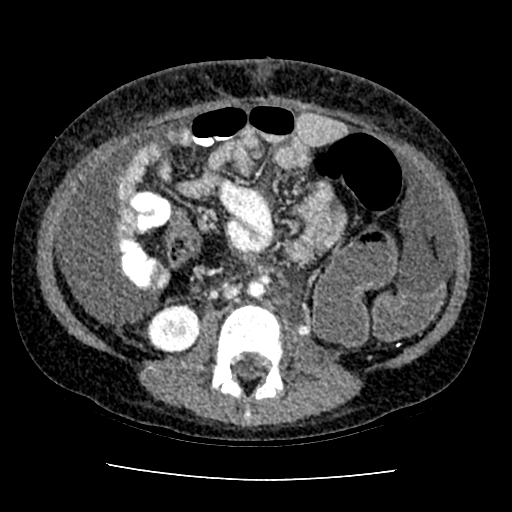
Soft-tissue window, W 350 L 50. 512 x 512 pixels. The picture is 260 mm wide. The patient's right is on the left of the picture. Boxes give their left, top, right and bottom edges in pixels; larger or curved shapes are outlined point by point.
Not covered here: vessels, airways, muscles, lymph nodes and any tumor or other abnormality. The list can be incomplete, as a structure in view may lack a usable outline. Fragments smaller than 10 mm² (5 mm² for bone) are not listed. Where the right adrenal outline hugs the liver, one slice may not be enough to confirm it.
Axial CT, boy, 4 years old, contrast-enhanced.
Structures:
Small bowel: outline (250, 104) (276, 104) (331, 116) (343, 120) (347, 131) (317, 148) (309, 163) (301, 169) (278, 170) (272, 163) (273, 144) (270, 142) (264, 145) (265, 155) (261, 163) (246, 179) (237, 173) (229, 160) (219, 167) (225, 178) (256, 190) (269, 206) (274, 238) (266, 252) (252, 258) (236, 254) (229, 246) (224, 222) (230, 215) (213, 192) (191, 200) (174, 190) (178, 182) (200, 176) (215, 143) (204, 147) (189, 142) (175, 147) (171, 157) (172, 178) (168, 183) (160, 180) (150, 163) (137, 190) (166, 196) (170, 203) (169, 215) (163, 225) (143, 232) (137, 239) (166, 267) (171, 279) (159, 295) (145, 293) (124, 275) (116, 239) (116, 196) (125, 167) (145, 145) (177, 128) (188, 117) (217, 106); outline (318, 179) (334, 186) (347, 211) (347, 227) (342, 236) (317, 262) (310, 267) (299, 268) (281, 256) (279, 245) (303, 233) (305, 224) (289, 216) (287, 211) (305, 193) (307, 185). Large bowel at left=162, top=205, right=202, bottom=271; left=183, top=144, right=202, bottom=167; outline (353, 130) (370, 131) (387, 141) (403, 168) (404, 186) (401, 196) (396, 205) (381, 216) (366, 210) (341, 182) (320, 178) (312, 169) (312, 160) (319, 150); outline (371, 222) (378, 224) (394, 239) (399, 259) (396, 276) (388, 285) (371, 288) (364, 293) (362, 301) (366, 307) (384, 290) (432, 288) (443, 279) (448, 292) (435, 317) (415, 335) (393, 342) (383, 342) (370, 335) (357, 347) (342, 347) (312, 333) (313, 287) (334, 250). Right kidney: left=147, top=305, right=200, bottom=352. The bone is at outline (245, 306) (256, 306) (268, 311) (279, 327) (277, 340) (281, 353) (276, 367) (282, 387) (276, 389) (272, 397) (258, 399) (256, 397) (258, 389) (266, 382) (273, 365) (258, 351) (241, 351) (229, 363) (231, 379) (240, 390) (237, 396) (228, 392) (224, 393) (221, 390) (221, 384) (217, 387) (212, 384) (218, 364) (218, 343) (222, 328) (235, 310). Body surface (skin): outline (247, 58) (310, 62) (380, 84) (421, 111) (448, 139) (467, 169) (488, 236) (490, 268) (487, 299) (479, 332) (466, 363) (453, 381) (431, 398) (371, 423) (318, 437) (284, 441) (204, 439) (143, 425) (106, 411) (57, 385) (28, 353) (14, 315) (12, 249) (22, 198) (46, 151) (83, 111) (132, 80) (182, 64).